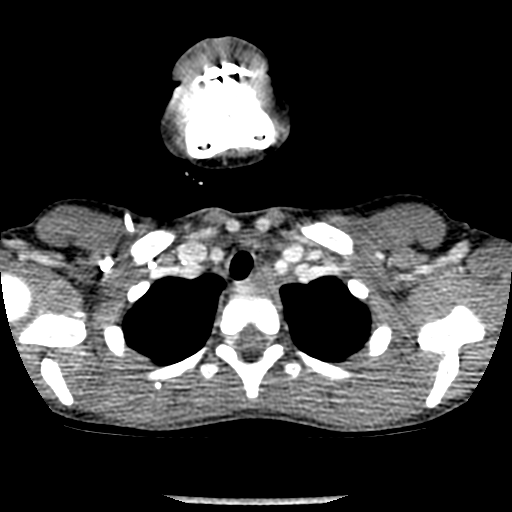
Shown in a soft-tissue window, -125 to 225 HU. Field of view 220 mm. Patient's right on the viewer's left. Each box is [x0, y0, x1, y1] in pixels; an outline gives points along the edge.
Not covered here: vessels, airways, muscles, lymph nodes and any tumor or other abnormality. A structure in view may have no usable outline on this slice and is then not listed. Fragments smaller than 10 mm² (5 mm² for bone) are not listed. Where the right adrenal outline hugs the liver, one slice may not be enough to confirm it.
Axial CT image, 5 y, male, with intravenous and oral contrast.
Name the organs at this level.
Spinal canal, right lung, left lung and esophagus.
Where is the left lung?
Outline 325,276 336,278 369,314 369,331 365,341 357,350 339,361 314,357 296,345 280,294 281,288 287,284 308,284; 10.3 cm².
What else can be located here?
- Spinal canal: outline 246,326 253,326 257,328 266,338 266,345 262,352 258,355 243,356 238,354 234,348 234,340 237,334
- Right lung: outline 205,274 220,277 224,286 217,297 209,335 199,349 179,361 161,364 127,343 125,318 153,284 163,278 193,280; 11.7 cm²
- Esophagus: outline 259,267 267,267 275,274 275,283 273,287 264,292 256,290 237,291 236,286 240,282 248,280 253,271; 1.3 cm²
- Bones: outline 4,276 15,277 22,282 28,289 30,298 24,314 11,320 9,320 9,315 7,313 7,305 5,303 4,296 5,293 3,291 2,278; outline 48,313 57,316 64,315 75,320 81,320 86,332 84,338 79,343 72,346 60,347 34,343 22,343 19,341 21,333 25,331 36,318; outline 44,359 51,360 57,364 61,372 61,376 72,397 72,402 70,404 68,405 63,403 56,395 53,389 45,382 41,374 40,363; [104, 326, 123, 355]; [127, 282, 149, 301]; outline 156,231 160,231 170,235 172,237 170,243 149,261 139,260 133,251 135,244 139,239 148,233; [152, 351, 202, 378]; outline 223,63 233,64 249,72 248,75 234,73 228,77 249,87 260,103 260,109 271,121 275,135 262,149 241,145 221,149 206,158 194,157 187,150 186,129 194,102 202,95 206,85 202,79 198,79 204,75 205,68 221,69; [201, 364, 217, 377]; outline 228,341 231,343 230,346 236,353 236,359 248,367 260,362 263,359 264,352 270,346 278,344 282,347 282,353 262,376 261,381 257,386 258,390 255,397 249,397 247,395 241,377 223,357 216,353 216,348 221,344 228,346; outline 239,296 242,299 246,297 248,299 256,298 268,300 275,308 278,316 279,326 277,331 273,334 267,334 259,329 254,322 248,321 233,335 224,333 219,324 222,320 223,311 231,300 236,299; [286, 364, 299, 376]; [301, 353, 345, 378]; outline 318,223 325,223 347,234 351,240 349,253 340,253 307,238 304,235 302,231 303,228; [348, 280, 368, 298]; [370, 326, 390, 356]; outline 456,306 463,306 469,310 482,325 484,333 480,340 464,343 457,349 458,373 439,402 430,407 426,404 426,399 434,386 435,373 446,354 423,349 418,338 426,325 443,319
- Skin surface: outline 393,194 425,198 470,225 509,238 511,244 510,305 485,368 469,395 458,406 423,423 381,431 334,432 280,421 239,420 187,430 146,431 75,421 52,408 37,388 1,308 1,231 28,221 62,200 92,199 147,215 168,217 203,208 340,207; outline 217,37 246,41 264,55 290,112 287,135 277,149 257,162 225,169 199,167 183,160 168,148 161,133 161,118 178,60 195,44